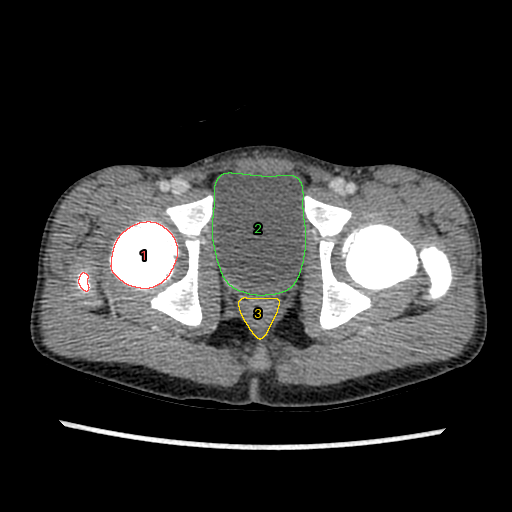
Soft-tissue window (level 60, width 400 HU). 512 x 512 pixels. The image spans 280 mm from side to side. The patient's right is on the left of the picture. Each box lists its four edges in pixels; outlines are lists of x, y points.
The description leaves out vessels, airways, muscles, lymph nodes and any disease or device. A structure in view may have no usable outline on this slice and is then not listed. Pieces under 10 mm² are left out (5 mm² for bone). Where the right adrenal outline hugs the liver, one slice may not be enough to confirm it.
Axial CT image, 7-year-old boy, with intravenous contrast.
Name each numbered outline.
1: right femoral head
2: urinary bladder
3: rectum
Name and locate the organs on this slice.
Right femoral head: left=78, top=272, right=89, bottom=291; outline (146, 221) (156, 222) (172, 234) (177, 245) (177, 257) (166, 279) (153, 287) (140, 288) (120, 280) (112, 272) (110, 265) (113, 247) (119, 235) (130, 226); 11.1 cm²
Urinary bladder: outline (228, 172) (293, 175) (301, 182) (305, 250) (299, 275) (285, 291) (249, 294) (233, 288) (222, 276) (212, 240) (212, 217) (215, 182) (221, 174); 30.5 cm²
Rectum: outline (243, 297) (277, 298) (279, 300) (277, 312) (266, 334) (260, 339) (252, 333) (240, 313) (238, 301); 3.6 cm²
Left proximal femur: outline (371, 225) (383, 225) (398, 231) (417, 253) (415, 271) (382, 289) (370, 289) (358, 283) (348, 273) (343, 262) (342, 252) (347, 239) (356, 231); outline (427, 247) (434, 247) (438, 249) (446, 257) (450, 270) (451, 277) (449, 287) (444, 293) (436, 298) (430, 296) (429, 291) (431, 280) (424, 267) (420, 255) (420, 251) (423, 248); 14.3 cm²
Other bones: outline (195, 239) (200, 242) (197, 269) (197, 298) (202, 317) (197, 325) (188, 325) (153, 308) (151, 306) (151, 300) (161, 291) (178, 282) (186, 275) (189, 268) (189, 253) (185, 242) (186, 240) (193, 241); outline (209, 195) (212, 197) (212, 211) (209, 220) (200, 230) (198, 235) (188, 236) (182, 233) (166, 212) (166, 210) (170, 207) (201, 200); outline (306, 196) (309, 196) (319, 202) (328, 205) (346, 209) (351, 213) (351, 215) (339, 232) (331, 236) (325, 235) (323, 237) (306, 215) (304, 200); outline (322, 240) (333, 242) (330, 254) (330, 265) (336, 280) (347, 284) (370, 299) (369, 307) (334, 328) (323, 328) (319, 319) (323, 301) (323, 281) (319, 256) (320, 242)
Skin surface: outline (253, 145) (289, 148) (346, 165) (398, 164) (430, 172) (450, 183) (473, 214) (481, 246) (487, 321) (485, 337) (477, 354) (453, 371) (367, 399) (332, 406) (278, 408) (160, 397) (76, 371) (38, 351) (32, 340) (30, 318) (40, 243) (48, 216) (68, 187) (80, 178) (109, 166) (179, 166) (225, 150)